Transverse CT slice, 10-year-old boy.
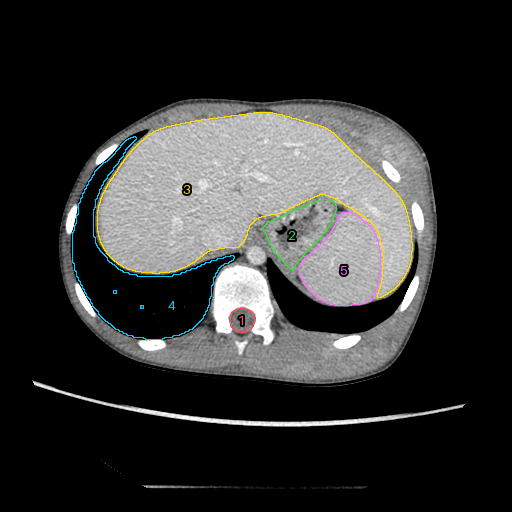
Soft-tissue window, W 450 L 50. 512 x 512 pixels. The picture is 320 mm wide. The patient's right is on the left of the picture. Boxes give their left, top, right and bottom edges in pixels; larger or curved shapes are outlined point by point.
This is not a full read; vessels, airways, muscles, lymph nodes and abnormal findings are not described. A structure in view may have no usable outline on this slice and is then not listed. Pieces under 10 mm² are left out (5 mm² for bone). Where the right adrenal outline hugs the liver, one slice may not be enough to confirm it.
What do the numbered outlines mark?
1: spinal canal
2: stomach
3: liver
4: right lung
5: spleen
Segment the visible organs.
Spinal canal: left=230, top=308, right=254, bottom=332. Right lung: outline (133, 136) (136, 139) (107, 176) (95, 200) (93, 235) (107, 259) (130, 274) (171, 276) (217, 258) (234, 256) (215, 274) (203, 318) (192, 329) (162, 339) (133, 337) (105, 321) (86, 296) (72, 262) (72, 232) (82, 193) (94, 171). The left lung is at outline (270, 261) (283, 277) (306, 298) (328, 308) (354, 308) (385, 300) (400, 288) (409, 274) (411, 278) (393, 311) (368, 329) (349, 333) (305, 329) (293, 323) (280, 308) (268, 277). Liver: outline (254, 112) (282, 114) (327, 128) (400, 197) (409, 220) (412, 251) (409, 267) (393, 290) (381, 297) (376, 296) (383, 261) (376, 228) (351, 208) (324, 194) (280, 213) (257, 218) (238, 247) (210, 250) (175, 271) (135, 271) (118, 264) (106, 253) (97, 231) (100, 198) (120, 164) (141, 140) (166, 126). Spleen: outline (343, 212) (351, 212) (365, 221) (373, 229) (379, 245) (378, 285) (373, 298) (365, 303) (327, 303) (308, 289) (299, 273) (302, 260) (325, 239). Stomach: outline (321, 199) (332, 200) (335, 203) (336, 210) (333, 219) (326, 231) (302, 256) (292, 270) (272, 249) (262, 227) (267, 222) (296, 208). Skeleton at left=66, top=206, right=76, bottom=233; outline (76, 284) (80, 287) (91, 306) (95, 314) (93, 316) (86, 310) (79, 300) (75, 290); left=96, top=144, right=116, bottom=163; left=139, top=340, right=165, bottom=350; outline (236, 265) (258, 271) (267, 285) (269, 301) (273, 309) (268, 326) (273, 337) (267, 344) (264, 343) (262, 335) (251, 330) (255, 323) (255, 314) (244, 306) (236, 307) (230, 312) (228, 321) (231, 331) (229, 333) (219, 332) (216, 329) (217, 322) (213, 312) (216, 282) (226, 268); left=236, top=342, right=246, bottom=353; left=333, top=335, right=360, bottom=349; left=382, top=160, right=400, bottom=182; outline (416, 276) (418, 278) (416, 292) (407, 307) (403, 310) (400, 310) (406, 292) (411, 282); left=411, top=202, right=424, bottom=230. Outer skin contour: outline (193, 98) (252, 102) (316, 98) (348, 102) (391, 119) (420, 146) (429, 166) (435, 202) (437, 234) (433, 262) (425, 297) (409, 338) (382, 372) (354, 383) (311, 387) (165, 371) (139, 364) (118, 353) (79, 315) (64, 282) (60, 232) (66, 207) (84, 169) (104, 145) (148, 114) (168, 104).